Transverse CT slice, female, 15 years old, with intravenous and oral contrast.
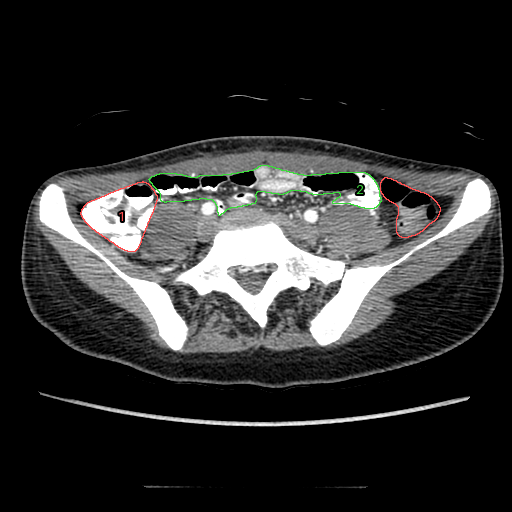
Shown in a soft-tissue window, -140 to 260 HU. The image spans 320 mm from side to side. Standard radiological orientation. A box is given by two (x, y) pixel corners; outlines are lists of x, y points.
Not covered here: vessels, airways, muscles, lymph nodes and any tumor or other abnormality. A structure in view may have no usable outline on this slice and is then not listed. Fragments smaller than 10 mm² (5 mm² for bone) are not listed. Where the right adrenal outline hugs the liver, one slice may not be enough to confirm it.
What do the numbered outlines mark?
1: large bowel
2: small bowel
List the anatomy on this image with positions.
Large bowel: outline (142, 181) (151, 186) (157, 195) (157, 200) (138, 248) (135, 251) (127, 251) (92, 229) (84, 221) (80, 212) (87, 202); outline (384, 177) (396, 180) (431, 196) (440, 207) (437, 218) (415, 235) (408, 237) (399, 236) (396, 232) (398, 207) (386, 199) (380, 191) (380, 182)
Small bowel: outline (260, 165) (304, 175) (365, 172) (376, 182) (381, 201) (374, 208) (364, 208) (349, 203) (332, 203) (340, 195) (338, 192) (312, 194) (291, 190) (278, 194) (258, 191) (255, 203) (231, 207) (218, 215) (211, 199) (161, 201) (159, 192) (148, 179) (159, 173) (191, 177) (230, 174) (252, 170)
Bone: outline (51, 184) (62, 190) (69, 218) (89, 244) (126, 275) (154, 282) (167, 293) (173, 308) (187, 329) (180, 348) (173, 349) (166, 343) (140, 297) (99, 255) (49, 227) (40, 219) (40, 198) (44, 190); outline (476, 179) (489, 190) (488, 210) (429, 241) (393, 265) (371, 287) (349, 325) (330, 343) (320, 344) (310, 327) (313, 319) (339, 291) (342, 284) (339, 279) (325, 283) (312, 277) (305, 289) (290, 286) (280, 290) (268, 306) (266, 322) (262, 326) (228, 293) (212, 290) (201, 294) (193, 286) (178, 280) (181, 274) (208, 254) (221, 230) (269, 222) (274, 223) (296, 247) (315, 256) (342, 262) (346, 270) (391, 264) (414, 246) (438, 234) (457, 211) (467, 185) with a hole (269, 262) (275, 263) (277, 268) (255, 295) (244, 290) (228, 274) (233, 265) (254, 266)
Body surface (skin): outline (225, 136) (300, 136) (330, 140) (413, 160) (458, 166) (485, 177) (495, 189) (499, 201) (503, 244) (503, 281) (490, 316) (465, 342) (427, 361) (341, 383) (291, 388) (176, 383) (85, 355) (63, 343) (30, 310) (21, 279) (24, 226) (28, 208) (38, 189) (52, 176) (66, 170) (109, 164) (189, 142)